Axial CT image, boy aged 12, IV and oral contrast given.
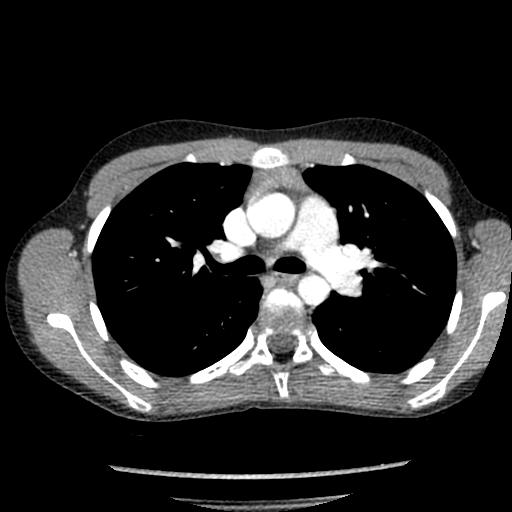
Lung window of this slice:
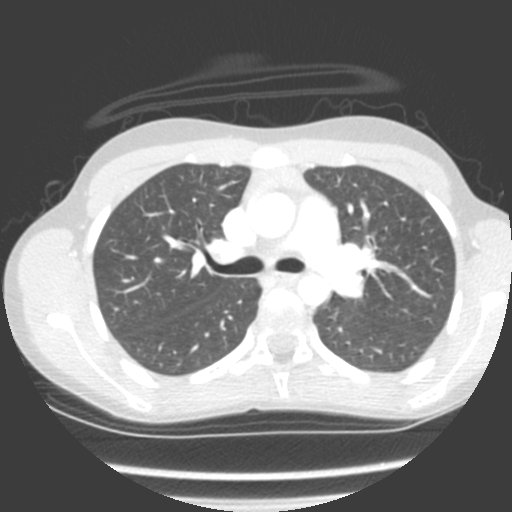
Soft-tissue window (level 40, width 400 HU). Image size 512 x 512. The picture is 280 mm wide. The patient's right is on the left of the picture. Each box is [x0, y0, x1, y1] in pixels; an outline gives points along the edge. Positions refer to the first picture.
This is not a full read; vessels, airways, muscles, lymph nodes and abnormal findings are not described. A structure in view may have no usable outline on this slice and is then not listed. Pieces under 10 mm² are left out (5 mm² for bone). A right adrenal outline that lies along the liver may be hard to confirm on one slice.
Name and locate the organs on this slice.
Right lung: outline 183,163 222,167 240,165 250,170 239,204 230,209 221,222 223,236 213,237 202,248 195,248 191,256 191,275 203,267 208,269 211,260 213,269 222,277 241,274 255,278 261,294 254,319 232,350 191,373 164,375 141,365 110,332 98,304 92,258 102,229 120,202 152,176 with a hole 166,235 181,241 183,246 172,248 164,238
Thymus: outline 288,167 297,170 301,179 307,186 305,190 285,185 273,184 261,188 249,198 246,197 250,185 257,172 262,170
Spinal canal: [270, 334, 292, 353]
Esophagus: [273, 273, 298, 282]
Left lung: outline 317,166 365,166 395,178 426,200 449,235 455,253 454,289 449,313 441,330 420,357 400,371 361,369 329,349 320,338 313,316 333,293 344,298 361,298 364,293 363,274 373,275 377,268 394,271 406,280 408,277 394,265 376,258 369,235 365,236 361,246 352,241 342,241 338,209 305,179 305,172 with a hole 362,202 370,213 366,221 360,205
Bones: outline 51,313 65,314 70,319 77,338 90,359 115,383 132,395 149,404 149,409 143,413 138,413 132,410 132,406 130,405 125,395 115,385 101,375 83,356 72,335 67,330 63,328 54,327 47,321 47,317; outline 106,207 109,208 108,215 99,231 92,249 88,251 87,243 90,228 100,212; [90, 303, 107, 340]; outline 122,360 128,361 141,368 156,385 154,387 148,387 138,383 125,372 121,364; outline 267,328 271,330 271,333 268,333 265,337 267,349 272,357 271,363 265,364 256,362 239,374 234,374 229,370 226,370 224,373 205,382 193,383 191,381 191,377 194,374 213,365 235,350 243,342 248,330 250,330 253,336 253,344 240,358 245,362 248,361 252,356 252,352 256,348 258,337 264,334; [252, 148, 287, 167]; [266, 289, 301, 309]; [274, 373, 287, 396]; outline 294,330 298,330 305,337 306,345 312,353 309,359 298,362 294,361 293,357 299,345 298,336 293,332; outline 314,331 316,332 319,341 331,353 350,366 363,372 368,377 368,380 366,382 355,382 350,377 343,374 330,376 326,375 320,368 326,361 311,344 311,334 309,332; [342, 154, 353, 164]; outline 428,359 432,359 434,363 431,369 426,374 417,381 410,383 405,383 403,381 416,365; outline 500,291 503,292 505,295 504,300 488,312 484,320 479,337 467,357 448,379 443,394 432,401 414,407 409,401 426,392 439,383 453,369 470,345 480,324 483,297 490,292; outline 427,192 439,200 448,211 455,227 455,235 452,235 437,211 429,201 426,196; outline 458,292 460,292 462,299 460,312 454,329 449,333 447,330 448,321 452,311 454,299
Skin surface: outline 346,117 387,120 427,137 447,155 479,199 510,219 510,301 489,360 474,388 460,404 421,419 389,419 307,409 250,409 184,421 135,421 114,415 58,385 24,354 12,331 2,295 8,262 26,231 68,194 88,162 108,142 139,126 170,119 201,120 248,128 285,128